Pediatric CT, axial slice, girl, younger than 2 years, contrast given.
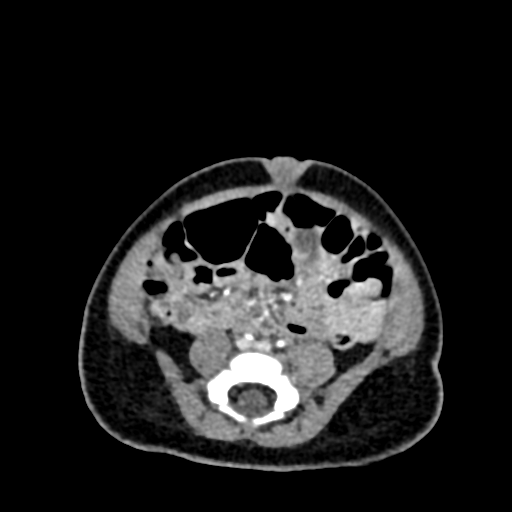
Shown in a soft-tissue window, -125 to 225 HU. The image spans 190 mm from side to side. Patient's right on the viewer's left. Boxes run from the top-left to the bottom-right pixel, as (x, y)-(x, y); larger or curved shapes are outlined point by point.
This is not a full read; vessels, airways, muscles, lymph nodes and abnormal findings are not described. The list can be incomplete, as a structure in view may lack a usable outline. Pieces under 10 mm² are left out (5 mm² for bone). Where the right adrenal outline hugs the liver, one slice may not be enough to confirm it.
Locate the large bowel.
Outline (267, 188) (284, 191) (284, 198) (272, 218) (293, 249) (295, 278) (286, 284) (273, 284) (245, 268) (240, 261) (217, 265) (207, 263) (213, 273) (214, 285) (191, 322) (173, 326) (148, 321) (140, 308) (140, 284) (148, 258) (166, 228) (187, 213); outline (286, 320) (294, 320) (324, 330) (346, 330) (354, 335) (356, 343) (350, 349) (340, 351) (334, 348) (328, 342) (320, 339) (302, 339) (289, 337) (286, 336) (281, 330) (282, 323); area 18.8 cm².
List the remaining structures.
Small bowel: outline (289, 189) (305, 192) (322, 204) (352, 215) (376, 232) (386, 244) (394, 266) (395, 298) (378, 338) (365, 345) (351, 330) (327, 329) (292, 318) (281, 322) (280, 336) (221, 328) (208, 328) (194, 334) (179, 331) (178, 328) (193, 324) (206, 306) (216, 286) (213, 267) (238, 262) (249, 273) (275, 286) (287, 286) (297, 280) (295, 248) (274, 220) (274, 214) (284, 203); area 23.8 cm²
Bone: outline (244, 353) (258, 353) (275, 359) (281, 366) (280, 373) (287, 378) (297, 391) (298, 400) (296, 404) (284, 411) (281, 417) (258, 424) (254, 423) (255, 419) (262, 418) (274, 411) (277, 399) (277, 393) (272, 387) (258, 381) (241, 381) (233, 384) (227, 390) (226, 405) (244, 418) (241, 421) (221, 410) (219, 405) (210, 399) (208, 383) (224, 370) (229, 370) (231, 361)
Body surface (skin): outline (245, 156) (295, 156) (346, 170) (387, 201) (419, 247) (437, 291) (443, 320) (443, 396) (433, 426) (402, 453) (354, 469) (257, 471) (218, 467) (127, 445) (113, 437) (92, 414) (80, 385) (78, 340) (90, 289) (106, 257) (138, 214) (175, 182) (205, 166)